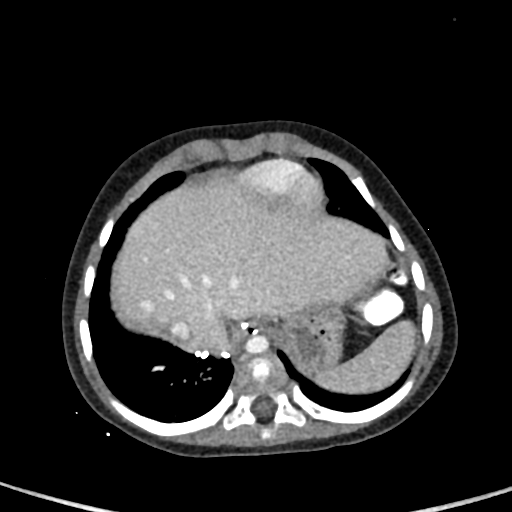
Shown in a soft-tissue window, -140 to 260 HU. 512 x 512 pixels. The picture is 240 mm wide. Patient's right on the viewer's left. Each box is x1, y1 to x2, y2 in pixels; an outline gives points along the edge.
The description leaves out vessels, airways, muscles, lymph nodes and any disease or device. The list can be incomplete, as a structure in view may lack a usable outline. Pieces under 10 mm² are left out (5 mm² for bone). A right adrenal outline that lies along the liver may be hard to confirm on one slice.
Axial CT image, male, 3 years old, with contrast.
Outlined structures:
Spinal canal at x1=252 y1=396 x2=277 y2=421. Right lung at outline [175, 172, 183, 175, 182, 180, 150, 201, 125, 228, 109, 267, 109, 309, 124, 331, 165, 342, 199, 360, 210, 357, 228, 360, 233, 372, 221, 398, 206, 412, 185, 421, 161, 421, 128, 406, 103, 379, 90, 335, 90, 300, 104, 249, 116, 223, 158, 179]; about 24.8 cm² on this slice. Left lung: outline [279, 350, 286, 354, 299, 371, 323, 388, 335, 392, 359, 394, 381, 390, 395, 382, 404, 373, 406, 374, 401, 384, 390, 395, 378, 403, 358, 411, 338, 411, 319, 405, 309, 399, 301, 391, 286, 372, 278, 356]; outline [310, 158, 319, 158, 330, 162, 348, 176, 366, 202, 384, 222, 388, 231, 387, 237, 383, 237, 352, 221, 334, 216, 329, 212, 328, 198, 321, 179, 308, 163]; about 10.1 cm² on this slice. Heart: outline [267, 160, 295, 162, 315, 176, 323, 198, 321, 210, 316, 216, 312, 219, 304, 219, 267, 208, 235, 191, 234, 183, 241, 171]; about 8.3 cm² on this slice. The esophagus is at x1=241 y1=320 x2=264 y2=340. The liver is at outline [208, 177, 230, 177, 235, 193, 266, 210, 305, 221, 338, 218, 372, 232, 383, 244, 386, 254, 380, 275, 346, 301, 313, 303, 281, 317, 225, 317, 223, 326, 227, 347, 221, 353, 212, 353, 205, 348, 189, 351, 161, 337, 128, 328, 114, 310, 111, 286, 114, 265, 130, 228, 159, 199, 192, 180]; about 66.6 cm² on this slice. Spleen at outline [401, 321, 410, 321, 414, 324, 416, 344, 409, 363, 391, 384, 373, 392, 347, 393, 328, 389, 316, 381, 318, 375, 355, 357, 384, 331]; about 8.6 cm² on this slice. Stomach at outline [314, 305, 337, 306, 344, 316, 344, 333, 341, 355, 336, 365, 310, 378, 302, 373, 288, 356, 282, 324, 286, 316]; about 8.0 cm² on this slice. Large intestine: outline [391, 262, 395, 262, 401, 268, 408, 280, 408, 284, 405, 288, 392, 283, 390, 284, 400, 296, 404, 308, 397, 316, 388, 322, 379, 326, 374, 326, 356, 315, 352, 310, 351, 305, 355, 301, 381, 287, 381, 277]; about 4.3 cm² on this slice. The skeleton is at x1=80 y1=320 x2=91 y2=359; x1=84 y1=266 x2=94 y2=295; x1=99 y1=220 x2=112 y2=246; outline [228, 390, 231, 390, 233, 394, 232, 402, 214, 424, 192, 432, 177, 435, 159, 435, 148, 431, 124, 417, 112, 404, 112, 401, 117, 402, 130, 411, 157, 422, 167, 424, 182, 423, 199, 418, 210, 411, 221, 401]; outline [242, 396, 254, 397, 249, 403, 249, 411, 254, 417, 254, 421, 252, 424, 243, 423, 228, 430, 224, 427, 224, 419, 233, 413, 238, 405, 239, 399]; x1=253 y1=359 x2=269 y2=378; outline [279, 394, 285, 394, 292, 408, 303, 416, 305, 421, 302, 425, 299, 426, 291, 422, 280, 422, 276, 424, 274, 418, 278, 409, 278, 403, 275, 398]; outline [409, 381, 411, 382, 411, 387, 393, 407, 369, 421, 359, 423, 333, 422, 325, 419, 315, 418, 296, 402, 293, 396, 293, 388, 294, 386, 297, 386, 301, 393, 313, 403, 337, 412, 351, 413, 362, 411, 379, 404, 397, 392]; x1=352 y1=177 x2=373 y2=205; x1=389 y1=225 x2=404 y2=250; x1=411 y1=262 x2=424 y2=289; x1=422 y1=304 x2=432 y2=341. Outer skin contour at outline [263, 120, 296, 121, 327, 130, 359, 149, 385, 175, 427, 234, 442, 264, 457, 320, 455, 355, 444, 378, 428, 399, 405, 420, 375, 437, 303, 453, 183, 457, 154, 448, 118, 429, 100, 416, 83, 397, 70, 372, 64, 350, 62, 300, 66, 274, 92, 204, 108, 178, 129, 156, 154, 140, 180, 130].